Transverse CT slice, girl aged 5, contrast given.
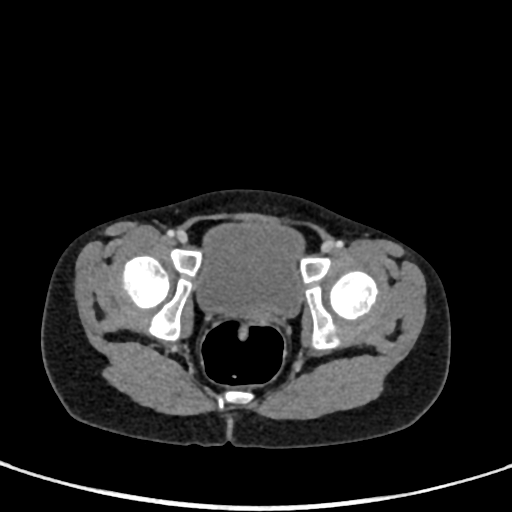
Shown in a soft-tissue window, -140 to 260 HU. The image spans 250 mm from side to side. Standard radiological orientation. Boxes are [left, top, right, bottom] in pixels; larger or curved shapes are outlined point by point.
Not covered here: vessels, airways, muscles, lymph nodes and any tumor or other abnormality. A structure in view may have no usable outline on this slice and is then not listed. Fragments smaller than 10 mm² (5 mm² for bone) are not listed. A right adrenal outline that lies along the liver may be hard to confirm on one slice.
On this slice:
| Organ or tissue | Where |
|---|---|
| Urinary bladder | outline 228,223 276,224 289,227 302,237 303,252 296,264 301,301 296,314 290,316 281,308 260,303 245,303 222,312 208,311 200,306 197,284 205,259 204,235 211,228 |
| Rectum | outline 231,318 272,324 283,333 285,361 281,372 273,381 256,388 230,389 216,386 204,376 199,359 202,336 213,324 |
| Uterus and cervix | [226, 304, 279, 321] |
| Right femoral head | [123, 256, 168, 308] |
| Left femoral head | [331, 271, 375, 318] |
| Other bones | outline 181,279 186,280 190,284 190,288 185,297 179,317 179,333 174,339 164,339 158,337 150,331 152,320 156,314 174,297 178,282; [171, 250, 201, 275]; [226, 392, 250, 403]; [301, 258, 329, 282]; outline 314,287 317,287 320,290 321,304 330,316 333,328 338,337 337,343 332,347 318,348 313,343 314,320 306,293 308,290 |
| Skin surface | outline 232,189 267,190 304,198 394,237 416,251 434,269 445,291 449,310 449,367 439,395 416,421 394,433 353,443 299,449 254,449 234,446 229,441 221,446 207,447 138,438 80,422 65,409 46,374 40,340 48,285 65,249 84,232 120,216 208,192 |